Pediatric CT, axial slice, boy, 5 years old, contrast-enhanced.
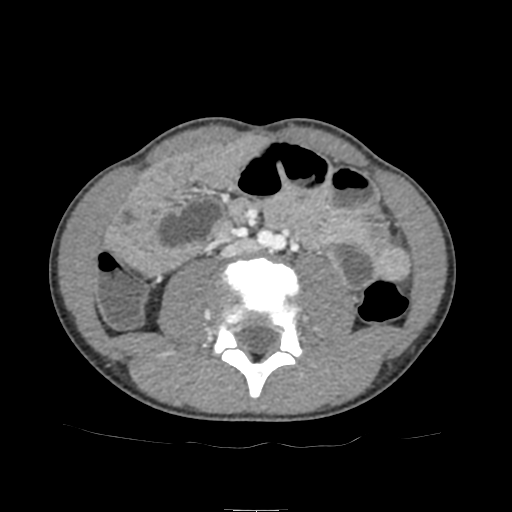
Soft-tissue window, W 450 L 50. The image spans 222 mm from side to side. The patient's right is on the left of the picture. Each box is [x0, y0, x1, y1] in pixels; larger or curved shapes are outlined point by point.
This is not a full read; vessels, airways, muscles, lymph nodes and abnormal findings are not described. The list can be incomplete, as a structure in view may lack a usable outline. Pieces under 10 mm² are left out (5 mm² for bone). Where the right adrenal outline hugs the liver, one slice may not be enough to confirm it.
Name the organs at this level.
Small intestine and large intestine.
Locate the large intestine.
Outline 102,249 107,249 138,278 152,281 147,299 146,320 140,327 116,330 107,325 100,315 96,298 95,276 97,255; outline 378,279 393,282 407,298 408,307 401,317 376,325 362,321 357,315 356,307 365,287.
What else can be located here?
Small intestine: outline 251,135 270,135 309,148 331,164 350,166 372,180 379,189 385,227 407,256 406,275 399,280 378,277 361,290 354,291 325,253 304,249 293,239 288,227 279,231 268,229 260,221 259,212 252,207 243,209 244,223 208,242 179,267 152,278 136,274 108,247 102,246 106,227 148,167 167,158 with a hole 195,181 210,187 233,188 242,195 228,205 216,195 202,196 179,205 178,197
Bones: outline 256,258 287,266 295,274 297,290 285,301 295,309 295,331 300,353 291,364 272,371 259,394 253,396 245,376 226,362 214,347 219,330 224,326 233,335 236,347 252,363 265,361 280,348 282,329 266,312 244,309 236,321 227,321 228,315 239,309 243,301 226,280 226,269 234,262
Skin surface: outline 211,117 259,124 311,119 333,125 414,180 440,212 451,238 455,260 454,288 447,313 433,338 412,364 388,387 367,401 340,413 298,421 216,421 183,417 147,405 114,385 83,356 64,329 50,290 49,261 56,230 70,203 97,174 157,136 185,122